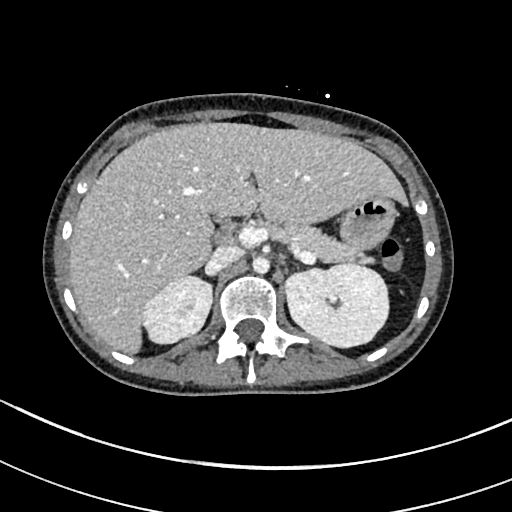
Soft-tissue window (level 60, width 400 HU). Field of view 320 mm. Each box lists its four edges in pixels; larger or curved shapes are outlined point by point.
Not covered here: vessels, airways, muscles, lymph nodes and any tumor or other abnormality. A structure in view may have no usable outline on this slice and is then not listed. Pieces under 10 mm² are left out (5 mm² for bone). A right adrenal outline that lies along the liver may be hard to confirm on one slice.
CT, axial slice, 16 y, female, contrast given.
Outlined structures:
Liver: outline (201, 123) (239, 123) (299, 130) (352, 142) (377, 156) (391, 170) (405, 193) (408, 205) (386, 195) (368, 196) (324, 220) (295, 224) (267, 219) (259, 207) (243, 216) (210, 214) (213, 229) (209, 236) (209, 258) (195, 269) (169, 280) (145, 301) (140, 311) (141, 344) (137, 353) (128, 355) (110, 346) (91, 328) (74, 299) (69, 280) (69, 258) (76, 215) (99, 175) (128, 146) (151, 134). The right kidney is at outline (181, 276) (196, 276) (212, 285) (211, 305) (205, 321) (193, 335) (171, 344) (154, 343) (148, 339) (147, 330) (142, 324) (143, 308) (154, 294). Duodenum at left=212, top=222, right=238, bottom=245. Vertebral canal: left=237, top=319, right=263, bottom=341. The pancreas is at outline (255, 218) (267, 221) (276, 226) (307, 225) (319, 228) (328, 236) (350, 248) (362, 251) (366, 256) (362, 259) (351, 261) (324, 262) (311, 251) (300, 249) (300, 246) (294, 241) (285, 244) (272, 239) (267, 229) (263, 226) (248, 226) (248, 221). Left kidney at outline (340, 263) (359, 264) (378, 273) (386, 285) (388, 296) (387, 318) (374, 336) (365, 343) (343, 348) (315, 337) (295, 322) (290, 315) (285, 292) (285, 280) (291, 274) (315, 267) (327, 270). The stomach is at left=340, top=198, right=395, bottom=249. Large bowel: left=378, top=236, right=404, bottom=272. The bone is at left=62, top=222, right=71, bottom=239; left=64, top=289, right=75, bottom=310; left=77, top=184, right=86, bottom=193; left=112, top=351, right=133, bottom=364; outline (244, 277) (260, 278) (271, 286) (275, 293) (277, 326) (288, 334) (306, 338) (308, 340) (306, 343) (290, 343) (282, 356) (260, 353) (256, 345) (258, 342) (263, 342) (261, 335) (264, 331) (264, 324) (255, 317) (245, 317) (232, 330) (238, 336) (237, 342) (244, 344) (245, 354) (237, 354) (220, 363) (216, 361) (219, 353) (218, 341) (226, 329) (220, 299) (230, 284); left=247, top=360, right=255, bottom=383; left=367, top=348, right=386, bottom=361; left=416, top=201, right=427, bottom=214; left=417, top=297, right=428, bottom=317; left=425, top=242, right=434, bottom=256. The body surface (skin) is at outline (224, 92) (299, 98) (378, 120) (407, 143) (431, 179) (451, 232) (451, 291) (443, 314) (427, 342) (392, 375) (365, 387) (332, 393) (169, 395) (133, 387) (104, 374) (80, 354) (60, 326) (44, 284) (42, 248) (50, 210) (70, 169) (125, 112) (156, 100).